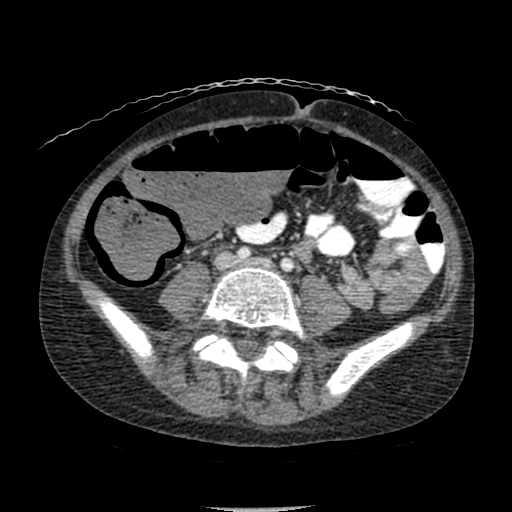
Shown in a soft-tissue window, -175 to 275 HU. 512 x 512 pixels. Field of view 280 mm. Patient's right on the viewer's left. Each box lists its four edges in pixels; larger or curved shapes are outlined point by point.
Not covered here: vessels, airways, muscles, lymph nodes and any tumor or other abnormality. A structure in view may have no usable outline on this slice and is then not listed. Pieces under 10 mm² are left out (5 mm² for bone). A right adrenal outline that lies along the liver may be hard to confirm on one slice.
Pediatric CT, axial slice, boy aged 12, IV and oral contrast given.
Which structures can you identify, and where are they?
[{"structure": "small intestine", "location": ["outline (283, 211) (293, 214) (293, 222) (287, 225) (274, 238) (263, 243) (249, 243) (243, 241) (238, 236) (236, 232) (236, 229) (238, 227) (252, 224) (268, 216) (278, 214)", "outline (331, 131) (364, 142) (405, 171) (433, 206) (445, 238) (445, 261) (438, 274) (414, 273) (393, 284) (386, 292) (373, 296) (366, 308) (347, 302) (337, 286) (340, 283) (340, 265) (346, 262) (357, 269) (373, 248) (377, 239) (374, 225) (339, 185) (309, 187) (302, 192) (287, 185) (288, 175) (297, 167) (325, 174) (337, 165) (329, 139)", "outline (321, 209) (328, 210) (333, 213) (351, 236) (353, 240) (353, 247) (346, 254) (337, 256) (318, 251) (316, 249) (317, 239) (306, 234) (308, 230) (309, 216)"], "area": "44.0 cm²"},
{"structure": "large intestine", "location": ["outline (262, 121) (292, 122) (324, 130) (334, 164) (327, 170) (301, 165) (292, 167) (284, 187) (271, 196) (272, 209) (269, 213) (239, 225) (224, 225) (199, 242) (187, 243) (181, 253) (165, 262) (163, 275) (151, 286) (138, 289) (124, 287) (104, 274) (82, 234) (82, 224) (102, 187) (121, 167) (155, 144) (183, 132)", "outline (415, 275) (427, 275) (431, 278) (415, 304) (409, 310) (397, 315) (383, 313) (379, 308) (383, 297) (393, 288)"], "area": "73.4 cm²"},
{"structure": "bones", "location": ["outline (101, 302) (109, 302) (114, 305) (143, 332) (147, 342) (151, 346) (151, 351) (149, 355) (144, 357) (140, 356) (130, 346) (130, 344) (105, 316) (102, 306) (100, 304)", "outline (212, 334) (216, 336) (218, 339) (223, 338) (229, 342) (235, 356) (246, 363) (246, 374) (244, 377) (242, 373) (235, 368) (222, 366) (211, 360) (203, 359) (200, 356) (200, 351) (198, 349) (195, 350) (193, 348) (200, 339)", "outline (243, 268) (259, 268) (272, 272) (285, 282) (302, 331) (300, 336) (295, 330) (277, 324) (249, 327) (225, 318) (218, 319) (206, 313) (214, 290) (222, 278) (230, 272)", "outline (276, 341) (283, 342) (292, 348) (297, 354) (297, 360) (292, 363) (292, 368) (290, 370) (260, 369) (256, 365) (258, 360) (265, 355) (266, 348) (269, 346) (273, 346) (274, 342)", "outline (408, 322) (411, 326) (410, 336) (401, 346) (392, 350) (371, 365) (345, 391) (340, 394) (331, 393) (326, 384) (350, 352) (359, 349)"]},
{"structure": "skin surface", "location": ["outline (243, 87) (278, 88) (302, 100) (335, 97) (372, 110) (421, 148) (452, 193) (473, 249) (473, 337) (467, 367) (457, 390) (439, 410) (423, 421) (391, 433) (346, 441) (290, 447) (220, 445) (166, 435) (115, 419) (80, 397) (52, 365) (40, 330) (40, 276) (50, 232) (70, 195) (111, 151) (157, 115) (202, 94)"]}]